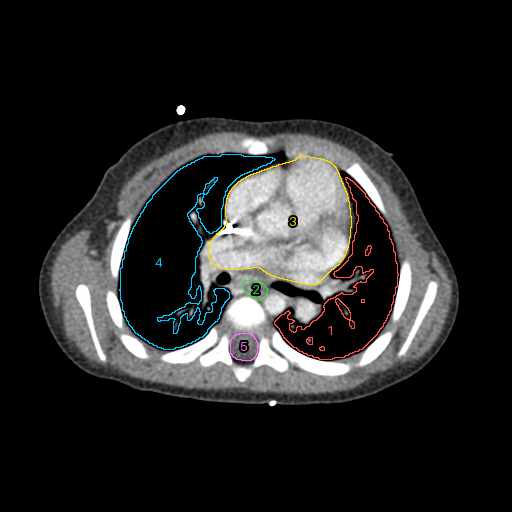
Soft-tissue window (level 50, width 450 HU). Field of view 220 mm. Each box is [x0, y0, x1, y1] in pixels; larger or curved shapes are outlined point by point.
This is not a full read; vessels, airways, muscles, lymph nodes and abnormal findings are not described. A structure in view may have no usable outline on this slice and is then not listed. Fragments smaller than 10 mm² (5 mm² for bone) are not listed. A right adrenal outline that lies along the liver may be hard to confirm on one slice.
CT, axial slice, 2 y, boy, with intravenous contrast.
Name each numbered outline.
1: left lung
2: esophagus
3: heart
4: right lung
5: spinal canal
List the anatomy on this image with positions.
- Right lung: outline 221,154 275,159 241,175 227,188 221,209 221,226 212,233 206,231 200,222 196,209 204,205 203,194 197,196 195,206 187,215 202,243 195,258 195,272 188,293 193,298 199,285 201,300 198,304 189,302 157,319 174,318 175,333 180,317 187,313 189,320 197,307 200,311 197,322 202,323 205,313 212,310 211,303 216,300 215,288 227,290 229,298 217,321 202,337 181,347 163,349 135,333 124,316 119,290 124,251 132,228 152,195 183,166 203,156
- Heart: outline 302,155 331,162 347,193 351,227 343,259 314,285 279,278 258,267 225,269 215,266 208,257 208,246 226,223 225,204 231,188 250,174
- Spinal canal: [230, 333, 258, 360]
- Esophagus: [242, 280, 267, 300]
- Left lung: outline 345,177 365,193 387,225 397,263 397,286 383,326 362,349 344,357 319,359 293,347 274,321 288,310 287,317 294,320 289,328 294,332 297,326 303,329 322,313 328,299 341,292 351,294 356,290 353,286 364,282 373,271 362,273 362,268 357,266 350,277 333,274 352,253 358,220 356,202
- Bones: outline 81,284 87,287 90,295 90,308 93,328 99,346 105,357 103,360 98,355 85,313 76,297 76,289; [107, 292, 122, 327]; [110, 219, 129, 276]; [121, 335, 147, 358]; outline 212,329 216,331 217,338 215,342 205,349 200,355 202,356 214,349 219,344 222,337 225,336 228,340 228,353 231,358 231,364 229,365 222,361 216,361 211,365 204,366 201,364 199,356 186,363 171,363 162,359 162,357 168,353 181,350 199,342 204,339; [227, 297, 264, 328]; [234, 368, 251, 381]; [242, 140, 266, 153]; outline 262,338 268,341 269,348 275,354 287,362 287,368 285,370 279,371 267,364 262,364 258,366 254,365 255,359 259,352 259,346; outline 275,332 290,348 298,353 314,360 346,364 349,366 349,369 342,374 333,376 321,375 308,371 295,362 289,360 273,345 272,337; outline 354,164 357,164 360,167 376,189 382,203 383,210 380,209 361,184 347,171; [359, 332, 391, 365]; outline 404,263 407,263 410,269 410,290 406,304 400,316 395,320 393,318 394,307 398,292 400,273; outline 430,282 434,282 436,284 436,292 433,301 418,326 407,349 404,353 400,355 399,353 412,329
- Skin surface: outline 186,117 324,120 366,136 393,158 409,181 444,249 457,283 457,310 451,329 441,347 422,368 385,389 353,400 301,405 244,404 137,389 91,374 67,356 52,335 40,302 40,273 44,259 57,236 111,166 147,135